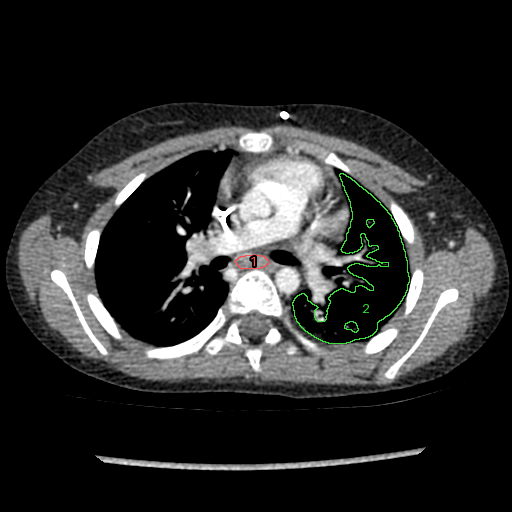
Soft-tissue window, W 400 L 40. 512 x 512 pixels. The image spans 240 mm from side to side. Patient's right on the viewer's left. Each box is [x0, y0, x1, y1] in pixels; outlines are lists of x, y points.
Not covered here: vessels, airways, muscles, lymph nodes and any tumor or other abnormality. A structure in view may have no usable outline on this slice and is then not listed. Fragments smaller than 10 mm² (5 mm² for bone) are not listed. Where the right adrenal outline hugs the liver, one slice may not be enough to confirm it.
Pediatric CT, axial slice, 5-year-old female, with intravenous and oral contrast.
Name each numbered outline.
1: esophagus
2: left lung
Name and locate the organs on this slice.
Right breast: outline 184,103 208,104 217,110 217,116 208,126 164,138 86,175 77,177 71,172 72,161 78,152 120,120 145,108; about 10.3 cm² on this slice
Right lung: outline 226,151 231,156 217,180 206,225 193,228 192,214 185,210 192,197 194,179 208,165 193,173 180,203 174,197 168,199 171,209 177,214 173,228 184,239 185,262 178,271 171,273 168,282 172,287 161,303 140,321 164,314 180,296 196,291 203,293 206,286 201,279 201,270 209,269 212,261 220,257 227,261 216,270 218,278 227,287 225,297 211,319 188,337 169,344 157,332 145,329 137,337 110,311 98,289 96,256 100,239 115,214 147,180 193,154; about 32.5 cm² on this slice
Heart: outline 261,156 312,161 333,176 345,202 346,217 330,246 315,250 242,245 224,230 219,220 224,187 240,168; about 21.6 cm² on this slice
Esophagus: [235, 254, 268, 269]
Spinal canal: [241, 312, 268, 337]
Left lung: outline 340,173 370,193 391,215 405,251 409,282 400,303 377,323 372,335 346,343 328,343 299,325 294,316 294,298 304,293 318,307 314,311 315,318 323,321 330,302 328,297 334,291 343,288 353,292 358,285 373,289 364,279 350,273 349,265 388,265 366,256 378,247 369,246 363,233 360,235 360,249 352,253 341,251 352,212; about 18.9 cm² on this slice
Left breast: outline 311,106 330,106 356,111 393,124 408,134 423,149 426,155 425,168 416,171 352,139 310,124 302,113; about 7.9 cm² on this slice
Skeleton: outline 54,270 59,270 65,276 71,293 88,327 95,338 105,349 106,352 104,354 98,349 86,333 74,309 72,301 68,297 68,295 51,278 51,273; [84, 231, 99, 266]; outline 90,295 94,296 109,314 116,328 119,336 118,337 115,337 109,333 95,316 88,301 88,297; [116, 174, 143, 203]; outline 219,310 221,310 224,318 222,324 196,351 170,358 160,358 150,355 150,353 153,350 172,347 193,338 204,330 214,320; [207, 340, 221, 353]; [226, 325, 241, 343]; [231, 270, 281, 315]; [240, 133, 271, 151]; [247, 350, 260, 370]; [265, 329, 279, 342]; [287, 346, 296, 354]; [325, 153, 347, 170]; [367, 329, 396, 353]; outline 453,288 457,290 457,299 447,303 437,312 425,335 416,348 399,366 395,374 392,377 387,377 386,373 388,370 410,350 421,335 424,327 436,306 435,305 440,295 447,289; [391, 205, 414, 241]; [406, 271, 423, 313]
Outer skin contour: outline 176,102 335,104 370,112 409,133 472,192 490,217 510,259 510,301 491,335 464,362 428,383 388,393 329,399 302,400 239,393 149,393 101,381 65,363 26,326 6,287 2,266 16,224 44,181 95,135 134,112